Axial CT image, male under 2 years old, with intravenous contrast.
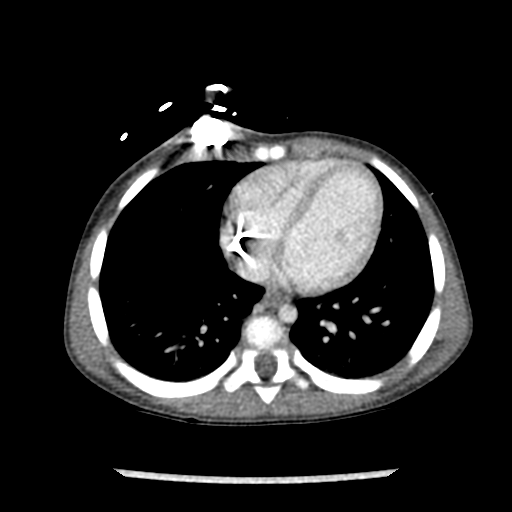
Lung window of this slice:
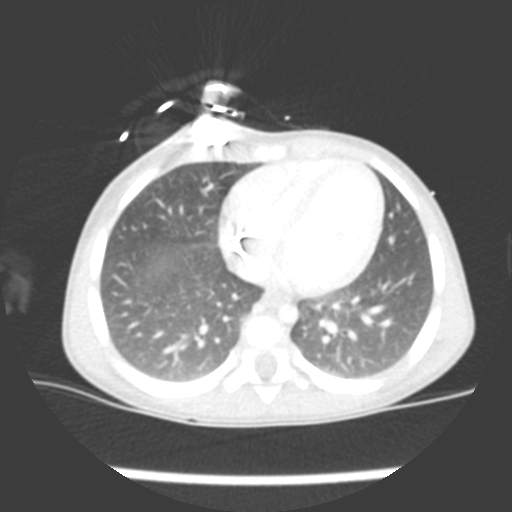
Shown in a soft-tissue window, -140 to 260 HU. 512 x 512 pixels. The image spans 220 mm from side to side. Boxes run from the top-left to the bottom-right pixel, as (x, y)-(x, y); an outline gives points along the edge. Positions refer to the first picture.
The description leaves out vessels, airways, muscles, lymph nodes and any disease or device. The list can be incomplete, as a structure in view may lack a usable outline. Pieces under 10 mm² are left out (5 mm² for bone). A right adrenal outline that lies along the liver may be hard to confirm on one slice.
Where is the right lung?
Outline (212, 161) (256, 165) (231, 187) (223, 201) (216, 246) (226, 267) (242, 280) (260, 287) (262, 292) (241, 318) (237, 341) (220, 364) (190, 375) (154, 375) (129, 362) (110, 335) (100, 293) (106, 245) (122, 211) (149, 183) (183, 164) with a hole (202, 323) (208, 326) (208, 330) (200, 347) (193, 335); area 44.6 cm².
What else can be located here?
Vertebral canal: (257, 355)-(273, 377)
Left lung: outline (378, 174) (400, 192) (421, 224) (429, 252) (433, 292) (427, 315) (406, 351) (378, 371) (353, 375) (308, 360) (292, 340) (290, 332) (300, 315) (298, 303) (302, 300) (310, 300) (318, 310) (324, 306) (339, 310) (341, 301) (337, 292) (351, 283) (370, 260) (384, 216) (384, 195) with a hole (376, 306) (380, 310) (372, 315) (373, 323) (369, 326) (360, 315) with a hole (325, 316) (340, 329) (326, 344) (321, 341) (325, 330) (318, 325); area 24.9 cm²
Heart: outline (312, 158) (333, 158) (362, 164) (377, 181) (381, 218) (375, 243) (364, 265) (343, 285) (313, 294) (273, 289) (240, 276) (226, 261) (220, 244) (222, 214) (231, 191) (242, 178) (258, 168) (275, 162); area 33.5 cm²
Esophagus: (264, 291)-(283, 306)
Bone: outline (90, 288) (93, 288) (97, 292) (101, 304) (107, 330) (105, 344) (103, 344) (96, 335) (91, 322) (88, 307) (88, 292); (90, 230)-(106, 278); outline (232, 352) (235, 356) (235, 364) (211, 389) (196, 395) (184, 397) (166, 398) (148, 393) (131, 382) (116, 366) (116, 362) (120, 362) (155, 380) (186, 383) (203, 378) (216, 370) (227, 360); outline (154, 169) (156, 171) (153, 176) (122, 207) (120, 207) (119, 205) (124, 194) (132, 184) (140, 176); outline (246, 350) (255, 350) (257, 352) (253, 359) (253, 363) (254, 370) (259, 378) (259, 381) (252, 382) (246, 380) (234, 390) (228, 391) (225, 388) (224, 383) (241, 366) (242, 355); (247, 317)-(281, 348); (256, 386)-(279, 403); (257, 147)-(283, 159); outline (278, 349) (284, 350) (286, 352) (288, 356) (289, 367) (295, 373) (302, 376) (308, 383) (305, 389) (302, 389) (290, 377) (281, 382) (275, 382) (273, 380) (273, 377) (278, 367) (277, 357) (273, 351); outline (296, 350) (307, 362) (326, 374) (337, 378) (349, 380) (375, 380) (379, 381) (380, 385) (372, 391) (359, 394) (336, 393) (324, 389) (317, 385) (313, 381) (311, 376) (294, 362) (294, 353); outline (374, 159) (380, 161) (390, 168) (405, 183) (415, 196) (417, 200) (417, 206) (415, 206) (396, 185) (372, 162); outline (436, 308) (439, 309) (440, 313) (438, 327) (435, 332) (435, 335) (422, 356) (417, 361) (412, 363) (410, 351) (430, 314); (429, 235)-(444, 291)
Body surface (skin): outline (212, 107) (238, 124) (255, 130) (324, 131) (366, 141) (392, 156) (416, 178) (431, 197) (449, 232) (471, 310) (469, 339) (448, 368) (416, 391) (370, 413) (313, 423) (222, 426) (169, 419) (141, 411) (97, 386) (76, 367) (65, 345) (64, 311) (72, 265) (90, 216) (107, 189) (124, 171)